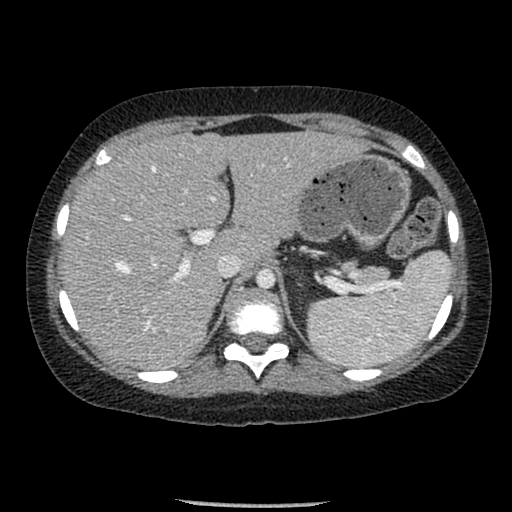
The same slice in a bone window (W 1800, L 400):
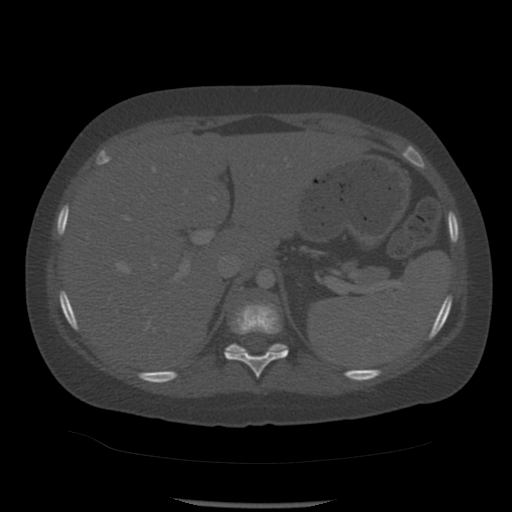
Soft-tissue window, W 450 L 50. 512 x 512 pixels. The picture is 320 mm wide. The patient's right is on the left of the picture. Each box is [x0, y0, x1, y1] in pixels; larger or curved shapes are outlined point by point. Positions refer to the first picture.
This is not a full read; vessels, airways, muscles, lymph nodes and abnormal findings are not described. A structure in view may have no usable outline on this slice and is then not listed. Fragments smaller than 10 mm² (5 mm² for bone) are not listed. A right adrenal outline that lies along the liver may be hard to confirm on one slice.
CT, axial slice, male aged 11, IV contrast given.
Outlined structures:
- Spinal canal: [244, 335, 266, 351]
- Liver: outline 286,132 352,138 368,148 324,165 304,182 293,202 293,231 287,238 259,255 228,252 217,259 217,272 223,281 213,316 205,337 183,361 166,369 146,370 121,363 98,349 80,328 62,271 62,248 70,212 86,177 128,150 171,136
- Spleen: outline 433,250 443,251 448,256 453,267 452,281 433,322 414,346 397,357 368,367 338,365 317,352 307,334 307,313 312,302 397,288 404,280 409,263
- Stomach: outline 361,154 390,160 405,172 410,194 400,220 380,244 367,251 347,230 327,241 304,239 298,233 294,220 294,207 302,189 325,167
- Pancreas: [339, 260, 392, 283]
- Large intestine: outline 427,196 435,199 441,207 440,224 435,242 404,258 391,258 386,250 389,237 408,218 418,201
- Right adrenal gland: outline 226,280 228,280 228,284 224,287 221,298 217,303 222,286
- Bones: [57, 206, 69, 234]; outline 62,291 66,293 72,307 77,323 76,329 68,322 60,305 60,293; [96, 150, 109, 164]; [139, 370, 176, 382]; outline 231,344 236,344 244,348 252,356 261,356 274,344 283,344 287,347 287,354 282,358 273,359 270,361 257,376 246,363 237,359 228,359 225,356 224,352 226,348; [236, 304, 279, 333]; [345, 369, 379, 381]; outline 409,146 411,146 421,157 423,162 422,167 415,165 403,155 404,151; outline 448,296 451,297 451,306 449,313 439,330 430,338 429,335 432,329 432,325 444,301; [448, 212, 458, 241]
- Skin surface: outline 284,84 345,88 392,100 413,112 431,129 457,166 479,208 491,264 491,310 487,336 479,362 470,377 455,392 436,401 365,417 290,425 231,427 182,423 99,407 72,394 54,376 40,352 26,301 26,252 34,216 46,186 72,143 100,114 143,94 200,86